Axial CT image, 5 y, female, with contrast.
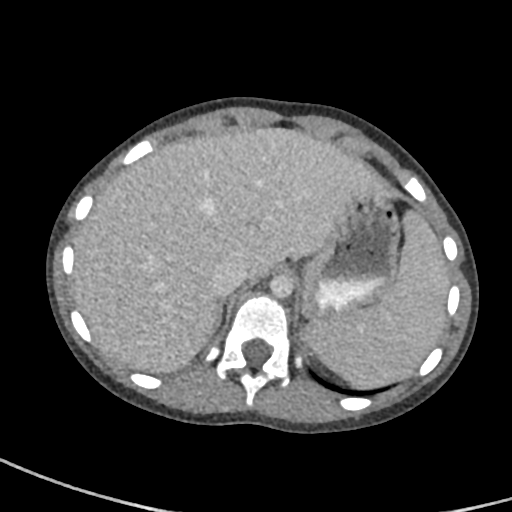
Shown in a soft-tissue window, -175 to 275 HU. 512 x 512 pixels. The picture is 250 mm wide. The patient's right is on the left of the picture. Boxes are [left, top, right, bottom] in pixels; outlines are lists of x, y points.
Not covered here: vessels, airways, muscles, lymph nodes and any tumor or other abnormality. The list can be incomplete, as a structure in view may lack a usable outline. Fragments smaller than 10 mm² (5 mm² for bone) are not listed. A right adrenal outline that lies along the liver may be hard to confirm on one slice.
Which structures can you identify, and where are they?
- Liver: outline 258,129 286,129 319,140 361,164 395,197 370,191 353,193 338,207 320,246 307,255 291,255 256,274 249,273 234,261 218,265 210,275 216,300 213,324 203,345 185,364 166,371 151,371 114,358 94,338 74,296 76,243 96,201 117,177 155,152 184,142
- Right adrenal: outline 220,302 223,306 220,322 208,340 217,318 218,306
- Vertebral canal: [244, 339, 269, 363]
- Left adrenal: outline 300,323 302,326 305,344 308,349 313,353 312,354 310,354 301,343 299,336
- Stomach: outline 357,193 382,196 393,206 398,223 393,282 379,299 349,313 328,318 304,317 301,313 303,269 320,251 343,204
- Spleen: outline 409,211 416,212 427,222 443,254 447,273 443,322 433,345 411,373 385,385 359,387 344,379 314,352 306,340 305,325 369,309 389,293 400,277 403,220
- Bone: [62, 247, 73, 273]; [71, 311, 90, 341]; [75, 196, 92, 219]; [123, 141, 152, 163]; [131, 374, 160, 388]; [206, 348, 218, 360]; outline 263,296 275,301 284,312 288,341 286,361 288,382 282,385 285,379 283,377 269,378 254,392 251,404 248,404 248,392 241,379 246,374 252,378 268,376 263,365 271,357 273,346 262,337 252,337 241,344 241,352 245,360 243,367 226,369 223,372 223,378 218,374 217,368 224,356 226,339 239,309 248,300; [341, 398, 370, 410]; [405, 178, 425, 200]; [420, 348, 441, 375]; [443, 237, 457, 260]; [447, 286, 459, 314]
- Body surface (skin): outline 228,97 322,104 369,122 419,163 459,218 477,272 475,327 469,345 450,377 414,408 376,425 326,433 295,433 248,424 187,423 152,413 113,394 83,368 68,347 54,318 46,284 50,235 67,197 98,161 144,126 181,108